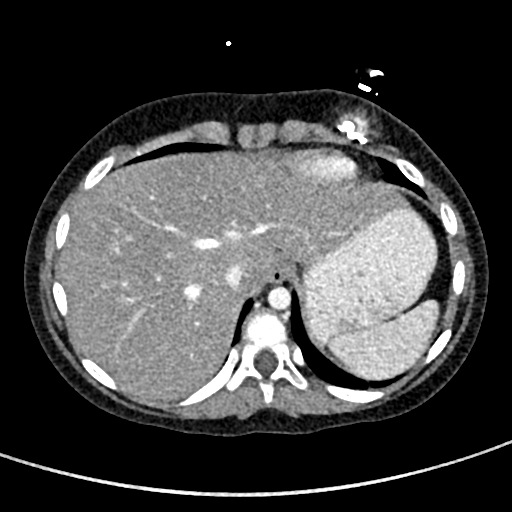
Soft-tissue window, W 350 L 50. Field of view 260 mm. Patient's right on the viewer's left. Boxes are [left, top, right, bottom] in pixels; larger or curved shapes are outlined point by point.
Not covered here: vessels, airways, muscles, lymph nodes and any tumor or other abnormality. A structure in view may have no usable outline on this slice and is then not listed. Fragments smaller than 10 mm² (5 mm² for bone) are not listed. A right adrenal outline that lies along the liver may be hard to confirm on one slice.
CT, axial slice, female, 5 years old, contrast given.
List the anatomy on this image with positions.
[{"structure": "liver", "location": ["outline 268,148 281,150 279,164 299,182 327,187 349,184 360,178 391,187 407,205 390,207 302,264 277,248 269,259 263,279 241,304 219,368 193,391 172,399 155,400 127,390 85,351 72,317 64,284 63,258 78,206 100,181 121,168 174,155 259,152"]},
{"structure": "right lung", "location": ["[149, 144, 213, 156]", "[242, 302, 250, 314]"]},
{"structure": "spinal canal", "location": ["[253, 350, 277, 375]"]},
{"structure": "esophagus", "location": ["[269, 264, 286, 284]"]},
{"structure": "heart", "location": ["[280, 147, 358, 185]"]},
{"structure": "left lung", "location": ["outline 294,303 296,303 298,306 303,328 313,346 338,368 362,380 365,383 362,387 344,387 326,381 308,365 302,350 294,339 292,333 292,312", "outline 385,162 392,164 407,179 410,184 409,186 400,185 388,181 382,169 382,164"]},
{"structure": "stomach", "location": ["outline 399,207 410,207 418,213 437,246 437,260 425,287 410,306 389,319 320,340 313,333 306,314 305,266 314,257"]},
{"structure": "spleen", "location": ["outline 430,300 437,303 437,318 427,347 412,364 391,377 374,379 357,373 339,360 327,345 328,340 334,336 379,326"]},
{"structure": "skeleton", "location": ["[53, 283, 66, 314]", "[56, 214, 69, 247]", "outline 86,359 93,362 106,373 113,381 115,387 109,387 96,379 85,368 82,361", "outline 110,157 113,159 113,161 109,169 95,184 87,188 85,186 85,182 89,173 96,165", "outline 266,314 274,316 282,325 285,338 280,343 287,347 289,360 305,381 306,386 302,389 282,376 273,379 271,375 278,366 278,357 270,346 265,345 253,355 253,367 260,375 259,378 246,375 231,390 224,384 197,402 182,404 218,374 228,360 230,352 234,349 237,353 237,359 229,376 230,379 232,378 240,367 245,347 254,343 248,336 248,327 257,316 261,317", "[260, 384, 273, 402]", "[294, 348, 303, 364]", "outline 329,386 350,390 380,392 382,394 379,397 370,401 353,402 334,395 329,391", "[396, 160, 423, 185]", "[426, 330, 450, 361]", "[440, 204, 457, 234]", "[453, 262, 464, 293]"]},
{"structure": "outer skin contour", "location": ["outline 306,89 354,92 372,100 427,143 467,196 485,243 488,285 481,325 463,363 440,390 406,413 303,436 256,433 220,438 183,433 128,421 89,402 68,384 46,355 32,325 24,293 24,260 30,231 38,209 58,174 100,129 124,112 146,102 193,92 265,93"]}]